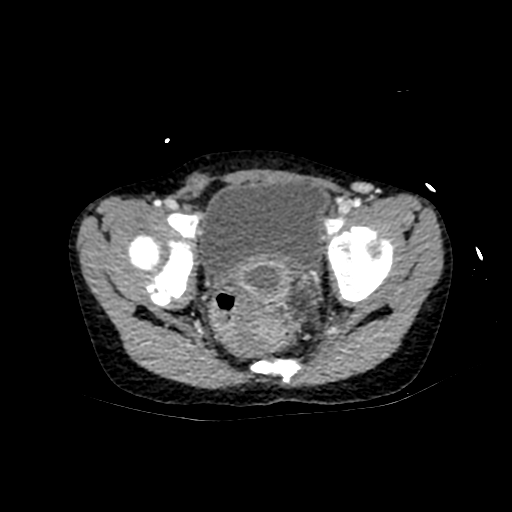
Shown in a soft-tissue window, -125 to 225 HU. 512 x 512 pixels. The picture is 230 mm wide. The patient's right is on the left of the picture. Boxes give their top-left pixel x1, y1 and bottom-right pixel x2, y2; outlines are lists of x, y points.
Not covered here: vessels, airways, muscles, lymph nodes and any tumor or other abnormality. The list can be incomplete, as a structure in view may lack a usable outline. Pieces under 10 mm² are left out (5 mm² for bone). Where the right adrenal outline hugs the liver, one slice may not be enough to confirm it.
Axial CT, 5-year-old boy, IV contrast given.
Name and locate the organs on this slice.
Right femoral head: x1=129 y1=236 x2=158 y2=269
Gonad (testis): x1=186 y1=173 x2=208 y2=189
Urinary bladder: outline [282, 180, 311, 182, 327, 194, 327, 203, 320, 215, 322, 247, 319, 261, 307, 267, 270, 255, 258, 255, 228, 272, 208, 270, 201, 258, 201, 233, 204, 216, 213, 197, 231, 186]
Rectum: outline [225, 287, 234, 287, 245, 292, 255, 301, 274, 308, 289, 320, 293, 320, 300, 313, 306, 314, 308, 319, 299, 326, 295, 344, 285, 351, 261, 357, 241, 357, 232, 353, 215, 336, 208, 319, 212, 295]
Other bones: outline [172, 241, 181, 242, 189, 246, 188, 249, 192, 255, 192, 265, 187, 276, 185, 289, 181, 295, 177, 298, 171, 296, 168, 303, 165, 305, 159, 305, 152, 300, 151, 295, 153, 293, 149, 292, 146, 287, 155, 282, 154, 278, 163, 270, 170, 259, 172, 249, 170, 242]; x1=168 y1=214 x2=197 y2=237; outline [262, 360, 270, 363, 273, 363, 278, 360, 291, 360, 295, 362, 299, 366, 299, 368, 290, 376, 289, 380, 286, 382, 283, 380, 283, 376, 279, 373, 262, 373, 251, 369, 251, 367, 256, 362]; x1=326 y1=219 x2=342 y2=233; outline [353, 226, 366, 227, 375, 232, 375, 238, 366, 245, 366, 250, 373, 259, 377, 259, 381, 255, 380, 248, 383, 240, 386, 240, 392, 247, 391, 265, 386, 276, 377, 287, 358, 301, 342, 297, 328, 254, 328, 247, 333, 238, 344, 232, 349, 232]
Skin surface: outline [232, 150, 273, 150, 302, 156, 414, 192, 434, 206, 451, 245, 451, 281, 441, 323, 429, 354, 418, 374, 403, 389, 368, 401, 337, 405, 169, 405, 125, 391, 105, 372, 90, 340, 70, 268, 69, 239, 76, 219, 89, 204, 116, 188, 158, 176, 205, 154]